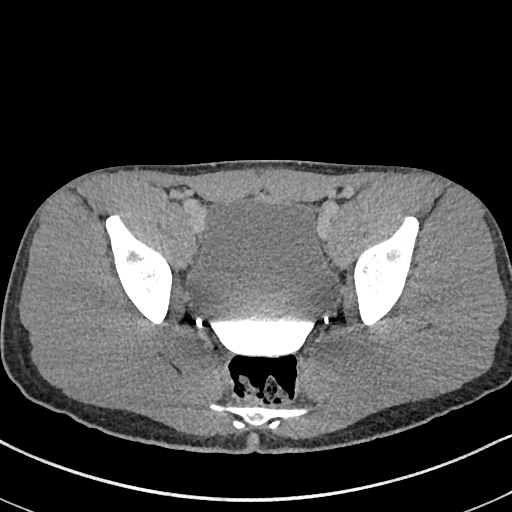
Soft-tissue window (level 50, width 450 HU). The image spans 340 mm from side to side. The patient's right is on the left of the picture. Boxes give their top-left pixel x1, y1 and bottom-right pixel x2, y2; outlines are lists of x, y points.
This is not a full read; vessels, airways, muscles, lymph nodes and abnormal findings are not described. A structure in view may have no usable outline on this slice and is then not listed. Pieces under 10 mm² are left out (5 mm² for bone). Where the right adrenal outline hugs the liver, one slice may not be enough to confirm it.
Axial CT, 15 y, male, contrast given.
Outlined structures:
| Label | Position |
|---|---|
| Urinary bladder | outline [254, 198, 309, 207, 314, 214, 315, 236, 321, 256, 338, 281, 335, 313, 319, 317, 300, 348, 290, 353, 243, 355, 228, 349, 209, 322, 194, 311, 186, 293, 189, 272, 202, 249, 203, 227, 209, 207] |
| Rectum | outline [230, 354, 246, 357, 296, 354, 299, 359, 299, 377, 295, 399, 287, 404, 271, 406, 242, 405, 236, 402, 224, 379, 224, 363] |
| Skeleton | outline [111, 215, 119, 216, 131, 234, 158, 252, 169, 266, 172, 276, 169, 302, 167, 311, 158, 324, 148, 319, 137, 308, 123, 288, 105, 225]; outline [212, 404, 222, 408, 262, 407, 268, 409, 301, 409, 305, 411, 298, 416, 292, 416, 287, 418, 280, 416, 271, 417, 263, 423, 255, 425, 247, 421, 241, 415, 227, 409, 223, 409, 221, 411, 215, 410, 210, 407]; x1=233 y1=421 x2=244 y2=428; x1=269 y1=421 x2=279 y2=428; outline [408, 216, 417, 220, 418, 231, 404, 286, 389, 310, 373, 324, 367, 325, 363, 322, 359, 311, 354, 281, 355, 266, 364, 251, 389, 239] |
| Outer skin contour | outline [227, 160, 307, 160, 405, 166, 439, 174, 471, 192, 492, 215, 510, 252, 510, 384, 469, 405, 394, 435, 327, 451, 275, 455, 194, 453, 128, 441, 86, 427, 29, 399, 1, 367, 0, 315, 1, 300, 22, 236, 41, 204, 73, 179, 102, 168] |